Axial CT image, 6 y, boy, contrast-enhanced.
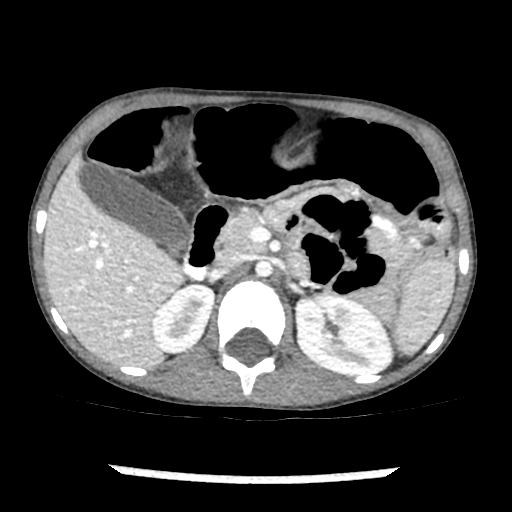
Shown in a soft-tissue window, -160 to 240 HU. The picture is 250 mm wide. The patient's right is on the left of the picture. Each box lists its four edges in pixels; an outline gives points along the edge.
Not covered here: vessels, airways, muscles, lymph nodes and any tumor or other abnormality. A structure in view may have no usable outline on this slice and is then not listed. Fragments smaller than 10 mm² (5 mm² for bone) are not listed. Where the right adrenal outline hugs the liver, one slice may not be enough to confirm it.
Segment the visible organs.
- Vertebral canal: left=232, top=329, right=267, bottom=363
- Liver: outline (80, 149) (82, 157) (75, 168) (74, 182) (88, 204) (106, 218) (154, 243) (179, 264) (185, 277) (185, 281) (156, 307) (150, 321) (151, 338) (165, 356) (158, 363) (132, 366) (99, 357) (74, 335) (52, 299) (44, 267) (50, 200) (60, 176)
- Gallbladder: outline (84, 161) (107, 166) (171, 204) (187, 223) (187, 239) (178, 245) (163, 245) (97, 210) (82, 194) (76, 181) (77, 168)
- Spleen: outline (429, 259) (443, 259) (453, 265) (455, 269) (453, 290) (445, 313) (434, 331) (416, 352) (405, 355) (396, 347) (394, 318) (410, 272) (418, 264)
- Stomach: left=168, top=124, right=188, bottom=149; left=287, top=131, right=310, bottom=149
- Pancreas: left=218, top=212, right=261, bottom=257
- Duodenum: left=183, top=202, right=230, bottom=280; left=286, top=251, right=306, bottom=278
- Small bowel: outline (318, 187) (333, 187) (365, 197) (402, 233) (421, 242) (422, 245) (397, 274) (391, 327) (387, 327) (363, 304) (344, 295) (327, 293) (310, 281) (306, 256) (290, 248) (266, 220) (263, 212) (269, 204); left=417, top=201, right=452, bottom=242
- Large bowel: outline (260, 101) (282, 104) (307, 114) (374, 119) (407, 130) (430, 157) (441, 182) (441, 198) (429, 199) (415, 211) (417, 223) (429, 239) (403, 231) (373, 198) (347, 183) (322, 183) (271, 201) (247, 202) (209, 194) (180, 161) (140, 175) (85, 156) (86, 146) (93, 135) (109, 120) (133, 108) (234, 105) with a hole (175, 122) (183, 122) (190, 128) (189, 146) (184, 150) (171, 150) (167, 145) (167, 131) with a hole (295, 129) (305, 130) (312, 136) (312, 145) (307, 150) (294, 150) (286, 145) (287, 134); outline (430, 244) (447, 244) (452, 246) (455, 249) (455, 260) (452, 261) (446, 258) (428, 257) (419, 261) (407, 272) (403, 280) (400, 292) (398, 286) (398, 279) (402, 268) (418, 250)
- Right kidney: outline (189, 285) (204, 286) (213, 292) (211, 311) (202, 334) (191, 347) (177, 353) (167, 353) (154, 340) (152, 334) (153, 319) (157, 310) (169, 298)
- Left kidney: outline (315, 294) (347, 298) (375, 315) (387, 334) (393, 352) (385, 369) (375, 374) (341, 373) (320, 365) (302, 351) (296, 336) (296, 304) (302, 298)
- Bone: left=36, top=210, right=46, bottom=232; left=51, top=308, right=67, bottom=332; left=121, top=366, right=145, bottom=375; outline (245, 281) (257, 281) (273, 290) (283, 311) (283, 331) (278, 343) (275, 344) (259, 328) (246, 326) (238, 330) (221, 348) (217, 321) (221, 302) (233, 287); outline (224, 354) (236, 359) (240, 363) (249, 368) (253, 367) (266, 358) (272, 358) (274, 368) (270, 372) (262, 372) (258, 374) (255, 377) (250, 392) (246, 394) (244, 393) (239, 375) (235, 371) (226, 369) (224, 367) (222, 363); left=356, top=375, right=379, bottom=383; left=426, top=334, right=443, bottom=353; left=459, top=249, right=468, bottom=273
- Body surface (skin): outline (162, 87) (356, 98) (397, 108) (436, 127) (449, 143) (459, 165) (471, 205) (476, 244) (476, 272) (471, 296) (457, 330) (442, 353) (419, 374) (390, 391) (319, 411) (194, 407) (167, 403) (113, 385) (78, 362) (54, 334) (36, 297) (28, 258) (28, 220) (32, 201) (52, 154) (87, 113) (112, 97)